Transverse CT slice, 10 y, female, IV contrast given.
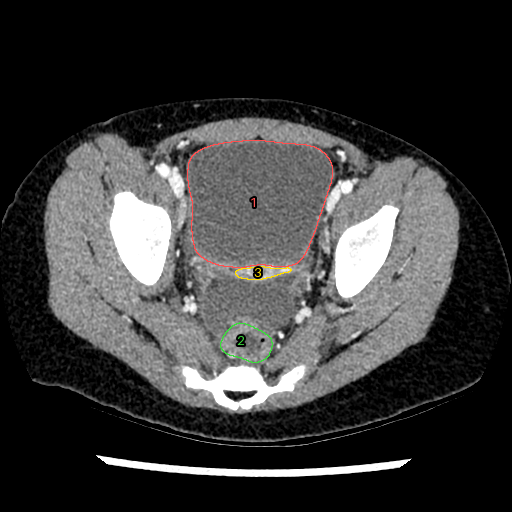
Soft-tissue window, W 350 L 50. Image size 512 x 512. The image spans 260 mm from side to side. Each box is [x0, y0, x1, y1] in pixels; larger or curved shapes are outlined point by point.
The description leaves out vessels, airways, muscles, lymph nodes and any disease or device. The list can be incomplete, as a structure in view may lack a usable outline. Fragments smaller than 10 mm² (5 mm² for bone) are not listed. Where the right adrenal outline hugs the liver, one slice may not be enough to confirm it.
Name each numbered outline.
1: urinary bladder
2: rectum
3: uterus and cervix
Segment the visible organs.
- Urinary bladder: outline 242,140 306,144 320,149 331,162 331,183 315,231 305,254 295,264 223,266 207,261 194,248 188,162 195,152 204,147
- Rectum: outline 239,322 253,326 271,338 271,350 265,359 258,362 251,362 240,357 229,355 221,349 220,342 223,335 232,325
- Uterus and cervix: outline 255,266 264,266 271,268 288,267 291,270 288,272 284,272 262,279 241,278 235,274 235,271 238,269
- Bones: outline 126,191 147,204 162,208 170,220 170,238 164,266 158,279 150,285 138,280 125,266 111,233 109,221 114,197; outline 239,366 254,368 263,381 271,387 277,385 281,377 295,367 303,366 304,371 303,375 294,383 291,391 270,394 261,403 254,404 247,409 241,406 232,409 221,405 215,400 210,391 188,387 185,383 186,378 182,373 185,367 189,367 194,369 204,380 209,381 215,379 227,368 with a hole 224,389 256,390 257,392 250,398 234,402 224,395; outline 385,205 398,209 386,258 375,275 360,291 350,297 344,297 339,293 335,283 335,251 339,239 348,228 370,218
- Skin surface: outline 219,97 285,99 344,114 409,142 440,162 465,185 486,213 510,260 510,300 489,358 474,383 454,395 377,423 273,445 251,446 206,439 148,423 69,391 44,385 31,375 1,300 0,271 1,215 26,175 57,143 90,124 145,106